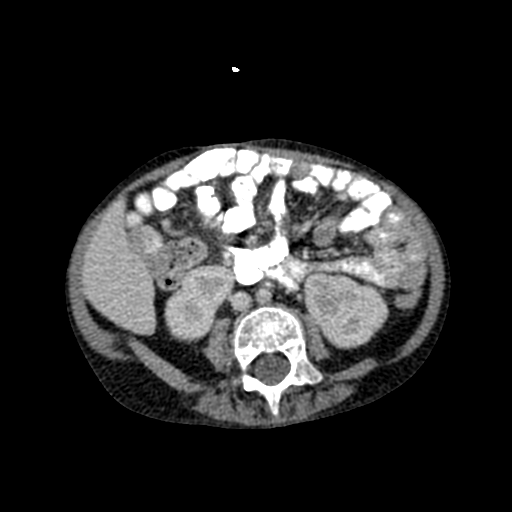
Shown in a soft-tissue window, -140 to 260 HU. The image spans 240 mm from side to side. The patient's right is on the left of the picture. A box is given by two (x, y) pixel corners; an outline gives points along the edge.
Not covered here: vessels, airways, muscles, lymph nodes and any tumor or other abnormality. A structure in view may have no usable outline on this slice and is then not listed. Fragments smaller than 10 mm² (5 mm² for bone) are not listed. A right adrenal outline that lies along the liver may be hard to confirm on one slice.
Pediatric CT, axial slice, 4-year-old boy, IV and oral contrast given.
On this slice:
The liver is at outline (121, 198) (126, 201) (123, 227) (127, 246) (144, 264) (152, 280) (154, 330) (151, 334) (131, 331) (117, 324) (87, 298) (82, 288) (86, 249) (110, 203). The small intestine is at outline (209, 148) (260, 150) (342, 166) (369, 178) (403, 209) (423, 235) (428, 248) (423, 283) (411, 291) (401, 291) (380, 287) (341, 271) (327, 270) (310, 271) (295, 294) (285, 293) (276, 281) (267, 277) (250, 284) (239, 282) (232, 254) (216, 242) (259, 247) (271, 240) (274, 222) (266, 207) (276, 181) (271, 175) (265, 176) (253, 199) (257, 223) (236, 234) (203, 226) (195, 213) (195, 187) (180, 188) (176, 192) (179, 202) (169, 211) (173, 225) (180, 228) (188, 219) (194, 224) (184, 235) (173, 236) (162, 229) (155, 213) (148, 215) (144, 222) (155, 226) (164, 240) (156, 253) (141, 259) (130, 245) (125, 224) (126, 212) (135, 207) (134, 193) (151, 189) with a hole (233, 172) (236, 176) (231, 182) (231, 189) (237, 203) (223, 210) (215, 187) (205, 182) (218, 174) (225, 177) with a hole (287, 185) (310, 197) (315, 197) (323, 185) (333, 192) (335, 199) (352, 202) (351, 208) (343, 215) (324, 215) (321, 222) (312, 228) (312, 242) (316, 247) (326, 247) (339, 232) (353, 231) (367, 243) (370, 253) (330, 261) (311, 261) (294, 255) (289, 241) (291, 215) (285, 195). The large intestine is at outline (189, 236) (196, 237) (205, 243) (207, 247) (206, 257) (186, 271) (177, 287) (170, 290) (162, 289) (153, 278) (145, 263) (146, 260) (157, 254) (170, 239) (182, 239); (394, 288)-(423, 308). Right kidney: outline (199, 266) (229, 268) (234, 273) (234, 282) (228, 295) (215, 311) (209, 331) (199, 339) (185, 341) (174, 337) (168, 331) (164, 319) (164, 307) (170, 295) (181, 286) (183, 277). Left kidney: outline (315, 273) (325, 273) (332, 277) (344, 275) (362, 286) (369, 285) (377, 291) (386, 304) (387, 316) (369, 341) (355, 347) (340, 348) (324, 335) (320, 325) (306, 308) (304, 297) (304, 281). The skeleton is at outline (264, 307) (279, 308) (294, 317) (299, 324) (305, 355) (322, 375) (315, 383) (290, 384) (283, 389) (279, 394) (276, 413) (273, 412) (265, 395) (256, 389) (246, 390) (242, 379) (246, 375) (267, 386) (274, 386) (290, 371) (291, 364) (288, 357) (275, 348) (272, 351) (263, 350) (242, 368) (235, 354) (234, 339) (241, 321). Outer skin contour at outline (268, 138) (304, 142) (357, 160) (394, 182) (424, 210) (443, 242) (450, 271) (449, 302) (439, 336) (421, 366) (401, 385) (370, 403) (328, 417) (281, 427) (232, 429) (174, 423) (137, 413) (122, 405) (105, 389) (86, 360) (70, 325) (65, 277) (78, 233) (98, 203) (127, 175) (150, 159) (188, 146).